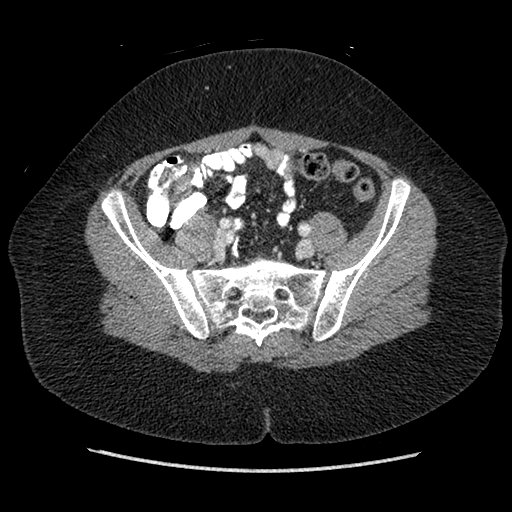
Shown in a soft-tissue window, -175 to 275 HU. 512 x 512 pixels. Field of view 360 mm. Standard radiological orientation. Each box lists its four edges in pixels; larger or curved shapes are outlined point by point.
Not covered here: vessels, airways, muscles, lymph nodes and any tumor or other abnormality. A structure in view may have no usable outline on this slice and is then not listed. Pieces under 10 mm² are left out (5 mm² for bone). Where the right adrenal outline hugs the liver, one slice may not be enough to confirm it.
CT, axial slice, male aged 13, with intravenous and oral contrast.
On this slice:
The small bowel is at outline (251, 142) (261, 142) (269, 149) (279, 148) (294, 153) (293, 179) (296, 206) (289, 215) (289, 222) (286, 227) (280, 227) (276, 221) (276, 216) (282, 210) (282, 204) (288, 197) (283, 189) (284, 179) (276, 171) (267, 168) (265, 162) (257, 155) (248, 157) (242, 164) (236, 163) (233, 171) (214, 170) (213, 177) (206, 178) (203, 181) (202, 188) (194, 187) (190, 192) (184, 186) (184, 179) (191, 161) (198, 162) (203, 155); outline (242, 173) (247, 173) (249, 175) (245, 185) (245, 200) (239, 207) (236, 209) (232, 209) (224, 200) (231, 188) (231, 185) (228, 181) (220, 177) (219, 175) (230, 174) (232, 176) (236, 176); left=231, top=235, right=239, bottom=258; left=232, top=217, right=244, bottom=232; area 19.9 cm². Large bowel at outline (170, 155) (179, 155) (187, 163) (187, 171) (182, 181) (183, 187) (190, 194) (199, 191) (206, 197) (205, 205) (179, 228) (175, 229) (170, 226) (172, 215) (170, 211) (165, 223) (159, 226) (153, 225) (146, 215) (146, 203) (151, 194) (147, 184) (150, 172) (157, 163); outline (303, 153) (322, 153) (326, 156) (327, 161) (330, 164) (337, 160) (347, 160) (354, 163) (358, 167) (359, 174) (353, 180) (348, 182) (343, 182) (331, 174) (322, 180) (308, 179) (302, 175) (296, 168) (296, 159) (300, 154); outline (364, 177) (371, 178) (375, 189) (373, 196) (365, 201) (357, 199) (353, 192) (356, 182); area 23.2 cm². Bone at outline (112, 192) (121, 194) (133, 230) (147, 253) (163, 266) (186, 270) (186, 276) (194, 289) (196, 299) (200, 303) (207, 321) (208, 332) (205, 337) (195, 336) (185, 326) (161, 280) (116, 231) (102, 208) (102, 202); outline (260, 260) (285, 263) (308, 270) (322, 270) (325, 274) (322, 278) (319, 294) (314, 303) (316, 298) (313, 295) (316, 292) (310, 284) (317, 275) (316, 273) (296, 273) (285, 278) (275, 277) (272, 280) (275, 285) (277, 283) (280, 286) (287, 287) (298, 307) (304, 310) (309, 308) (307, 310) (307, 320) (299, 328) (289, 329) (282, 327) (277, 331) (270, 332) (258, 345) (254, 338) (247, 334) (237, 333) (234, 324) (226, 324) (238, 316) (238, 310) (244, 302) (251, 306) (245, 307) (241, 311) (241, 314) (257, 324) (260, 324) (266, 318) (272, 318) (274, 316) (274, 311) (271, 308) (265, 309) (271, 304) (280, 315) (287, 305) (286, 302) (290, 296) (289, 293) (282, 287) (278, 287) (273, 292) (273, 301) (267, 296) (262, 298) (250, 296) (247, 299) (242, 299) (245, 292) (240, 286) (232, 286) (223, 293) (222, 297) (222, 289) (229, 280) (223, 277) (221, 281) (218, 281) (219, 276) (205, 276) (205, 282) (209, 283) (202, 291) (205, 293) (204, 297) (207, 301) (210, 304) (216, 301) (225, 302) (221, 311) (218, 310) (216, 312) (219, 315) (219, 322) (217, 324) (210, 311) (210, 308) (214, 306) (207, 305) (200, 296) (195, 286) (192, 272) (194, 270) (241, 268); outline (395, 180) (402, 180) (409, 186) (409, 193) (396, 228) (358, 278) (348, 298) (339, 327) (328, 337) (318, 340) (314, 336) (314, 323) (331, 273) (334, 270) (339, 271) (355, 265) (373, 245) (380, 232) (392, 183). The body surface (skin) is at outline (252, 47) (312, 52) (341, 62) (368, 79) (483, 189) (507, 231) (508, 248) (501, 276) (501, 324) (484, 368) (464, 390) (437, 409) (384, 433) (324, 445) (289, 444) (274, 439) (262, 439) (243, 446) (201, 445) (150, 437) (71, 407) (39, 383) (26, 360) (20, 325) (20, 296) (8, 252) (12, 229) (26, 205) (96, 122) (145, 78) (181, 59).